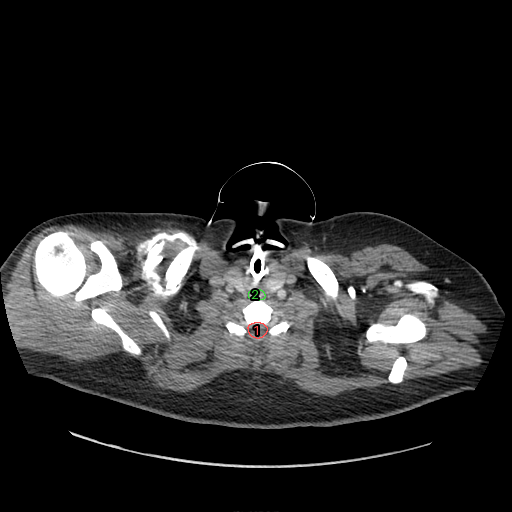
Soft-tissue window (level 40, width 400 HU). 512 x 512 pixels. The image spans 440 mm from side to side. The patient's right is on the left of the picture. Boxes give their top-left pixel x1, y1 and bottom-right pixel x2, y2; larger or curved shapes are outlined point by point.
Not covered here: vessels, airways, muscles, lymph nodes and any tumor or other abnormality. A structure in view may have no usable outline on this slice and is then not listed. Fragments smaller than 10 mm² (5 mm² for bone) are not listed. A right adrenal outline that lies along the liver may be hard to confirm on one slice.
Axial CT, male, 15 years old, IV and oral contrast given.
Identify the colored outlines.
1: spinal canal
2: esophagus
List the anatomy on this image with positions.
Spinal canal: x1=247 y1=322 x2=267 y2=338. Esophagus: x1=248 y1=289 x2=265 y2=300; about 1.3 cm² on this slice. The skeleton is at x1=35 y1=232 x2=85 y2=296; outline [150, 312, 155, 312, 159, 316, 162, 324, 167, 331, 167, 335, 154, 321, 150, 315]; outline [191, 240, 194, 242, 196, 249, 193, 252, 187, 270, 178, 284, 179, 287, 175, 292, 168, 295, 163, 295, 162, 293, 166, 290, 165, 285, 167, 283, 167, 269, 174, 258, 182, 250, 190, 245, 188, 242]; x1=226 y1=322 x2=245 y2=335; x1=243 y1=300 x2=272 y2=324; x1=270 y1=322 x2=288 y2=335; outline [309, 257, 318, 259, 323, 262, 333, 273, 337, 281, 337, 294, 334, 297, 329, 295, 312, 275, 308, 267, 307, 259]; x1=366 y1=314 x2=425 y2=343; x1=389 y1=357 x2=406 y2=382. The outer skin contour is at outline [84, 212, 167, 212, 226, 219, 234, 226, 233, 241, 236, 244, 255, 237, 275, 240, 279, 234, 278, 224, 284, 219, 324, 220, 352, 212, 384, 214, 416, 228, 477, 269, 501, 307, 501, 326, 489, 359, 471, 389, 396, 415, 329, 427, 279, 429, 231, 427, 167, 417, 34, 375, 18, 350, 1, 291, 1, 264, 23, 237, 39, 224, 59, 216].